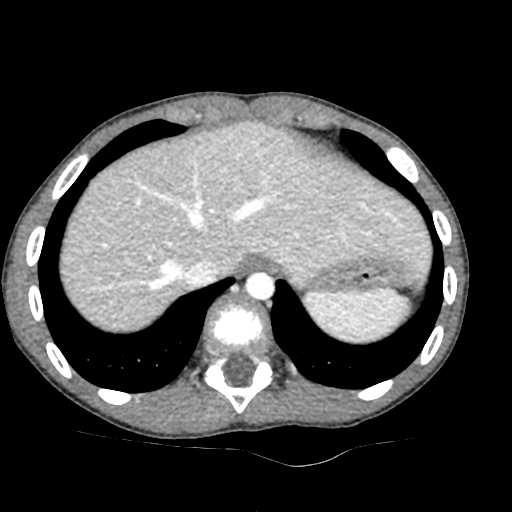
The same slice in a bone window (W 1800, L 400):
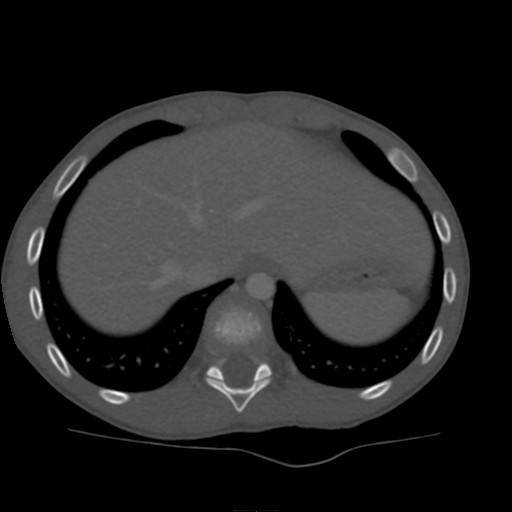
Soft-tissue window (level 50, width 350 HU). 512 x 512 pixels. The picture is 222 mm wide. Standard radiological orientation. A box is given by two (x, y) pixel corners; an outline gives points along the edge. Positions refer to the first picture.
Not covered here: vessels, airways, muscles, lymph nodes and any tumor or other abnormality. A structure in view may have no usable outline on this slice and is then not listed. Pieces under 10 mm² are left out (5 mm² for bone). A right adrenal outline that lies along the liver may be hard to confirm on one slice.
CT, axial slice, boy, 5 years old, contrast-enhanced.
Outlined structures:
- Right lung: outline (151, 120) (164, 120) (184, 129) (126, 151) (87, 181) (67, 216) (57, 253) (57, 275) (63, 294) (84, 321) (115, 336) (145, 330) (182, 296) (227, 278) (232, 283) (207, 307) (195, 347) (170, 381) (149, 391) (121, 391) (102, 387) (83, 377) (54, 341) (44, 315) (38, 261) (52, 213) (88, 163) (117, 136); area 26.0 cm²
- Liver: outline (252, 121) (274, 124) (292, 133) (309, 159) (329, 155) (343, 158) (407, 200) (421, 218) (431, 241) (429, 267) (422, 287) (417, 288) (408, 281) (398, 260) (362, 252) (330, 262) (306, 286) (298, 289) (278, 261) (248, 250) (239, 256) (238, 271) (220, 279) (219, 266) (210, 259) (198, 259) (188, 264) (181, 274) (189, 289) (143, 327) (114, 332) (88, 320) (73, 304) (64, 287) (61, 252) (68, 224) (90, 183) (111, 164) (141, 150); area 86.5 cm²
- Vertebral canal: (224, 352)-(252, 383)
- Esophagus: (246, 257)-(261, 270)
- Left lung: outline (344, 130) (368, 138) (413, 187) (430, 214) (443, 257) (441, 305) (420, 351) (392, 377) (366, 387) (353, 388) (325, 385) (308, 378) (277, 343) (271, 319) (277, 282) (282, 280) (287, 284) (310, 320) (326, 336) (350, 346) (367, 346) (394, 334) (424, 303) (434, 263) (434, 243) (418, 206) (361, 164) (343, 143) (340, 135); area 20.3 cm²
- Spleen: outline (374, 288) (390, 289) (399, 293) (408, 302) (409, 309) (395, 329) (373, 341) (354, 343) (333, 336) (315, 321) (303, 303) (305, 295) (314, 291); area 8.4 cm²
- Heart: (305, 143)-(320, 157)
- Stomach: outline (355, 254) (374, 254) (397, 261) (403, 268) (407, 286) (393, 288) (383, 286) (326, 288) (306, 291) (309, 285) (329, 264); area 5.0 cm²
- Bone: (26, 226)-(44, 265); (28, 286)-(42, 320); (46, 343)-(71, 377); outline (82, 155) (84, 155) (87, 158) (83, 168) (67, 189) (59, 197) (54, 198) (52, 193) (59, 177) (73, 160); (98, 389)-(130, 404); outline (219, 360) (224, 360) (220, 365) (220, 369) (224, 377) (223, 380) (228, 386) (233, 388) (249, 387) (253, 382) (255, 371) (260, 362) (265, 362) (270, 367) (271, 379) (269, 383) (262, 388) (240, 412) (235, 409) (232, 403) (221, 392) (209, 385) (205, 379) (206, 372) (209, 367) (214, 365); (213, 308)-(261, 344); (358, 380)-(392, 400); outline (392, 148) (398, 148) (402, 150) (413, 162) (417, 170) (417, 179) (414, 182) (404, 176) (389, 160) (387, 153); (421, 326)-(443, 364); (433, 211)-(451, 244); (443, 267)-(456, 303)
- Body surface (skin): outline (203, 91) (295, 92) (341, 106) (404, 142) (447, 197) (459, 223) (467, 255) (467, 294) (461, 325) (449, 354) (437, 371) (391, 409) (348, 427) (290, 426) (202, 439) (159, 439) (126, 431) (90, 413) (52, 385) (20, 349) (1, 303) (4, 299) (1, 253) (28, 201) (64, 158) (107, 121) (173, 96)